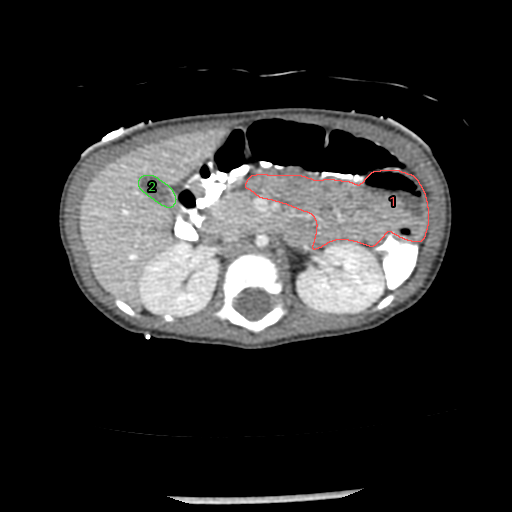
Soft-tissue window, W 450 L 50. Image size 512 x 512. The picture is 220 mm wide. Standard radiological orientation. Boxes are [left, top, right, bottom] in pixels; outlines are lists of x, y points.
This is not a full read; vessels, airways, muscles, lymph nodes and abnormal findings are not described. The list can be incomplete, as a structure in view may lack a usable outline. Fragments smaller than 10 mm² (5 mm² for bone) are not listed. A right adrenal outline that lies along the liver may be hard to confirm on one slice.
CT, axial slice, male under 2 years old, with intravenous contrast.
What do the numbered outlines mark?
1: small intestine
2: gallbladder
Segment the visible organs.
Liver: outline 214,128 225,128 227,132 173,184 148,173 137,179 138,189 171,213 172,238 148,257 135,275 134,286 141,309 136,311 110,292 92,271 79,223 84,190 99,170 128,152 182,134; 21.3 cm²
Gallbladder: outline 143,175 153,175 167,184 172,189 176,199 173,206 166,207 161,205 139,188 138,180; 1.5 cm²
Right kidney: outline 175,242 190,244 195,257 215,258 219,263 217,281 209,302 199,311 179,317 157,315 151,313 143,304 138,279 146,263; 8.5 cm²
Large intestine: outline 267,116 306,120 367,136 386,145 411,169 375,169 357,183 332,177 315,178 302,173 251,173 214,202 201,223 196,242 178,239 174,235 174,216 177,190 182,182 233,128; outline 388,233 407,242 421,244 417,262 412,273 399,287 393,290 389,290 387,288 384,270 378,257 373,251 373,248 377,246; 24.7 cm²
Duodenum: outline 269,214 291,215 311,221 314,225 311,243 306,247 296,248 285,244 275,235 258,232 228,243 208,245 200,235 201,228 209,216 237,219; 5.1 cm²
Pancreas: outline 235,191 247,192 250,195 258,211 256,213 245,216 216,215 214,213 214,207 216,203 227,194; 1.6 cm²
Spinal canal: outline 248,287 257,287 264,290 271,299 271,309 265,315 258,319 251,319 243,316 237,311 234,305 234,301 238,293 241,290
Small intestine: outline 380,170 411,174 421,185 428,207 428,225 421,241 407,240 388,231 373,246 336,239 313,249 317,225 310,213 259,197 245,187 247,179 256,174 301,175 314,180 334,179 358,185 371,172; 16.9 cm²
Left kidney: outline 335,242 350,242 367,249 377,260 383,275 384,289 381,295 374,303 357,313 319,311 303,303 296,292 296,275 313,267 317,256 326,246; 9.0 cm²
Bones: [116, 300, 134, 315]; outline 248,254 261,255 268,259 276,269 277,277 275,281 281,285 277,293 270,293 258,286 244,287 232,299 232,307 250,322 260,320 278,305 281,307 283,311 281,316 274,323 259,331 235,324 227,318 222,318 216,314 224,305 224,283 228,267 239,257; [378, 295, 393, 308]
Skin surface: outline 294,112 355,112 386,118 418,136 435,157 449,194 449,237 433,280 414,303 390,319 361,331 248,349 136,333 107,317 84,294 74,277 62,242 60,202 72,169 95,142 127,126 180,116 247,114 271,117